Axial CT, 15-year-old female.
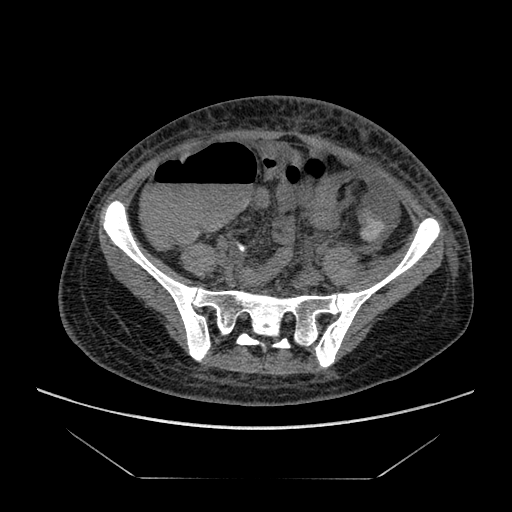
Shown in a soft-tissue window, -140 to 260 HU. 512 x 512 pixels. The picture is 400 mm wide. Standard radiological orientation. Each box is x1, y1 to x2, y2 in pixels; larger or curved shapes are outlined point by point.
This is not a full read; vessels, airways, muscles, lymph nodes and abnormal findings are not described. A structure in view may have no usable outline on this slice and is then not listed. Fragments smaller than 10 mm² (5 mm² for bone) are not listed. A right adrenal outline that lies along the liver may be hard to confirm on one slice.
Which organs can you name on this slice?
Small intestine and large intestine.
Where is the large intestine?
Outline [225, 138, 247, 144, 259, 159, 258, 181, 250, 203, 215, 231, 170, 251, 155, 249, 137, 219, 138, 199, 147, 177, 158, 163, 170, 156, 203, 142]; x1=302 y1=157 x2=328 y2=179; x1=357 y1=208 x2=383 y2=241; about 67.0 cm² on this slice.
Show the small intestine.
Outline [257, 140, 285, 141, 295, 146, 302, 154, 299, 169, 313, 182, 348, 169, 355, 178, 350, 184, 352, 201, 340, 213, 335, 229, 314, 228, 296, 207, 290, 262, 267, 282, 245, 287, 239, 282, 232, 262, 232, 241, 238, 240, 246, 250, 241, 269, 270, 260, 280, 245, 271, 237, 277, 212, 277, 181, 263, 180, 264, 167, 256, 148]; about 43.2 cm² on this slice.
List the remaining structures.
Skeleton: outline [113, 202, 123, 206, 131, 235, 143, 256, 171, 279, 209, 292, 234, 290, 278, 299, 347, 294, 370, 288, 399, 265, 423, 221, 432, 218, 437, 222, 439, 231, 410, 267, 360, 304, 330, 364, 320, 364, 316, 347, 328, 327, 340, 316, 338, 311, 318, 312, 314, 317, 316, 337, 308, 345, 300, 345, 295, 340, 297, 317, 292, 311, 281, 315, 277, 333, 269, 335, 255, 331, 250, 313, 241, 309, 235, 314, 231, 330, 224, 334, 217, 324, 217, 310, 212, 305, 192, 306, 204, 318, 209, 338, 206, 352, 196, 359, 190, 354, 184, 322, 172, 295, 119, 247, 104, 228, 106, 210]; x1=237 y1=334 x2=257 y2=344; x1=275 y1=339 x2=288 y2=347
Outer skin contour: outline [253, 96, 311, 98, 363, 116, 408, 148, 454, 205, 465, 228, 471, 256, 471, 316, 465, 330, 454, 342, 410, 373, 357, 393, 298, 405, 252, 407, 208, 403, 167, 395, 124, 379, 93, 361, 66, 332, 58, 305, 62, 269, 82, 215, 108, 171, 136, 144, 177, 118, 213, 104]